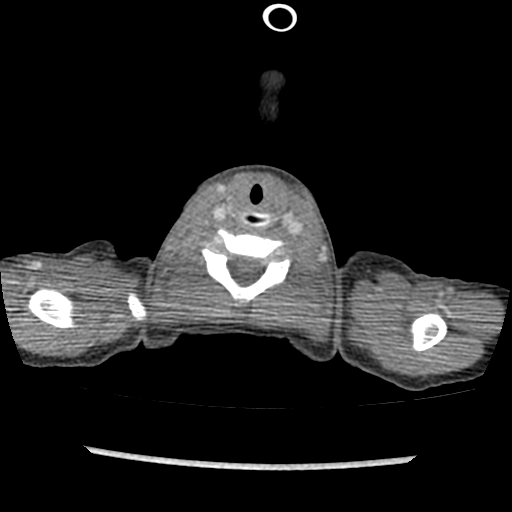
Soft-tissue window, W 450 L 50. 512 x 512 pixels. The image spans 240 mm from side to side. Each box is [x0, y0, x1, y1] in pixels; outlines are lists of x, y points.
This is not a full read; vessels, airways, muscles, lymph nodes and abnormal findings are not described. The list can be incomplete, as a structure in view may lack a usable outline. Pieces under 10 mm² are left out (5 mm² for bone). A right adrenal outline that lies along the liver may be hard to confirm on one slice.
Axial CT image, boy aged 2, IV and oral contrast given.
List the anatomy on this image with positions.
Spinal canal at outline 235,256 253,258 260,261 263,264 263,270 255,283 248,286 243,286 240,285 233,278 230,272 230,263. The bones are at outline 42,289 56,291 68,300 71,306 69,310 69,317 72,326 56,327 40,319 30,309 29,304 31,297; [128, 294, 144, 319]; outline 205,248 226,257 226,269 233,282 239,288 247,288 255,283 264,274 272,261 282,262 286,259 289,260 288,270 283,279 267,287 253,298 249,300 244,297 235,298 208,271 206,261 202,253 202,250; outline 220,229 234,236 240,234 255,235 261,238 268,238 271,240 279,241 281,242 281,244 264,257 242,255 231,252 226,248 223,239 218,233; [252, 213, 269, 226]; outline 425,314 437,314 445,324 446,331 444,336 437,343 435,343 425,350 419,351 414,347 414,333 412,327 413,323. Skin surface: outline 258,163 287,172 308,189 340,253 376,252 426,274 482,282 501,289 507,298 506,309 493,349 480,372 459,383 408,390 343,361 309,357 280,340 240,334 188,336 162,347 126,351 86,367 40,367 24,358 1,303 1,258 28,252 63,251 94,241 106,243 127,256 148,254 162,242 200,184 224,170; outline 269,70 276,70 285,77 287,82 287,101 285,115 279,129 270,137 262,138 256,134 252,127 250,121 250,104 257,79 260,75.